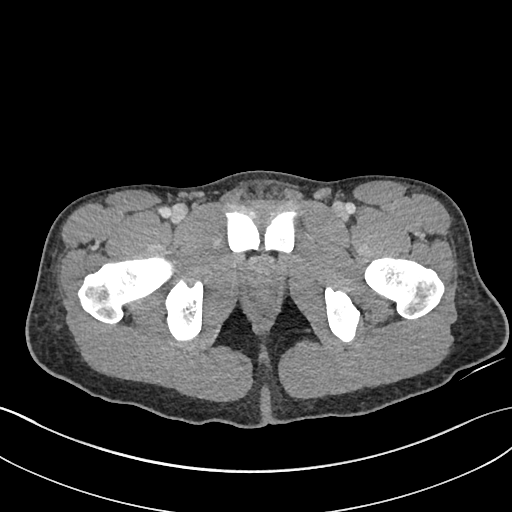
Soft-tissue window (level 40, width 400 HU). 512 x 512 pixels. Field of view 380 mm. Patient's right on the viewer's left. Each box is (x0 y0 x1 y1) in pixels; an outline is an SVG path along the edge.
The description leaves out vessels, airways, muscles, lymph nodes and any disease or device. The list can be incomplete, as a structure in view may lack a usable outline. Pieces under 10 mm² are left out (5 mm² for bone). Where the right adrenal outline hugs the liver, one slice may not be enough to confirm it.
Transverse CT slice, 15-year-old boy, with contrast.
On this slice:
The right proximal femur is at outline M150 257L167 258L173 264L174 272L152 292L122 303L120 307L123 315L118 321L109 323L99 320L83 308L78 291L87 275L97 272L104 264L144 260Z; 21.0 cm². Prostate: outline M256 254H267L275 259L278 266V276L277 280L274 283L267 285H255L249 283L246 280L244 275V266L247 260Z; 5.2 cm². Rectum at outline M257 288H270L274 290L276 293L274 312L268 320L257 319L254 317L250 310L249 297L252 291Z; 4.3 cm². Left proximal femur: outline M379 258L413 261L426 269L433 270L444 289L437 304L416 318L409 319L400 315L396 309L397 303L373 289L364 278L366 268Z; 18.0 cm². Other bones: outline M180 280H182L189 288L198 281L203 288L201 328L195 336L188 340L176 339L169 330L167 323L168 311L166 307V298Z; outline M235 211L243 213L250 217L256 227L259 237L257 249L250 248L239 252H235L230 248L228 243V218L226 214Z; outline M289 211H293L295 213L292 218L294 234L293 248L289 252H285L278 249H266L264 242L267 227L278 214Z; outline M328 287L335 292H343L359 312L355 334L349 341H343L340 339L329 326L325 302V290Z. Skin surface: outline M255 170L281 172L322 182L357 176H395L418 180L442 191L460 210L469 231L479 275L510 323V338L506 345L493 359L456 375L440 387L376 411L350 417L304 419L256 429L225 423H185L134 405L105 401L48 373L37 364L26 341V319L46 238L68 205L83 196L109 188L139 184L189 188Z.